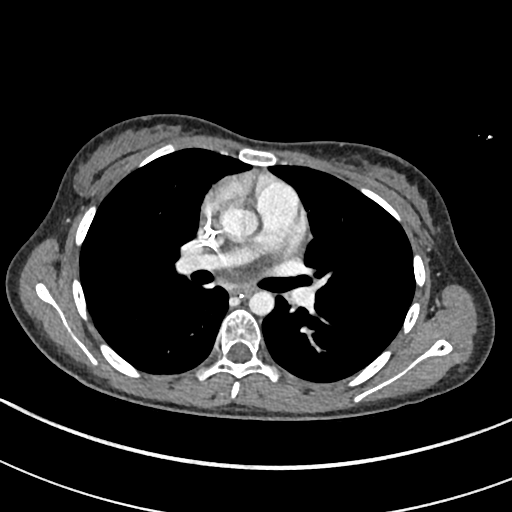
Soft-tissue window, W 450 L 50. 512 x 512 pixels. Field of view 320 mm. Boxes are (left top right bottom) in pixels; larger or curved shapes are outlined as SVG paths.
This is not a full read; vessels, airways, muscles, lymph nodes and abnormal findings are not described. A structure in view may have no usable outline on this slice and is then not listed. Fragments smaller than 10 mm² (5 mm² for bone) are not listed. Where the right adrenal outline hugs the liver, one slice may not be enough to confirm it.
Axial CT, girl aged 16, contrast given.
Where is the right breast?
Outline M152 124H182L187 126L191 132L152 143L120 157L93 177L83 195H78L74 191L72 187L74 170L96 145L118 131Z; area 10.9 cm².
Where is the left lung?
Outline M303 275L308 276L311 279V282L308 285H298L286 291H271L269 289H265L260 285V283L265 278H294Z; outline M274 166L310 168L348 184L397 221L411 248L415 287L401 326L374 359L334 381H311L295 375L274 360L264 339L262 323L274 309L277 296L287 303L290 314L304 308L328 325L329 322L317 313L314 305L316 293L333 273L330 270L317 277V270L304 262L306 249L314 238L308 220L309 211L298 192L271 171Z with a hole M302 325L315 331L312 337L324 352L318 353L307 337L299 332Z; area 80.2 cm².
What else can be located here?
- Vertebral canal: outline M237 343L244 344L249 349V356L247 360L241 363L234 362L229 357L230 348L233 344Z
- Right lung: outline M188 148L209 150L243 164L241 171L228 173L211 183L199 205L195 234L179 246V256L173 263L175 272L189 280L195 272L207 271L212 279L200 285L205 290L217 286L222 288L227 293V310L211 349L202 361L178 373H150L127 361L94 324L80 279V252L98 208L122 180L157 158Z; area 91.1 cm²
- Heart: outline M244 173H267L296 194L308 227V241L297 272L235 275L217 271L206 260L198 238L204 199L220 180Z; area 37.4 cm²
- Esophagus: (231 287 251 305)
- Left breast: outline M337 152L356 154L382 162L397 168L411 177L425 193L433 208L438 224L439 237L435 238L433 236L415 207L401 194L376 179L334 163L330 158Z; area 9.2 cm²
- Bone: outline M39 283L45 286L63 314L66 322L70 325V329L77 339L84 345L95 359L97 362L96 364L91 362L77 342L72 339L68 331L64 327V323L59 312L50 303L44 301L38 296L35 287Z; outline M75 280L79 283L83 293L86 314L85 318H83L80 315L74 301L72 285Z; outline M92 207L95 209L93 217L82 241L78 244L76 242L77 228L85 213Z; outline M102 345H106L128 363L136 371L138 375L136 377H132L116 369L104 357L101 350Z; outline M168 145H170L173 148L172 151L164 153L143 165H140L149 155L156 150Z; outline M236 310L246 312L254 319L259 330V341L255 356L263 365H273L276 367L278 375L275 381L258 371H252L241 377H237L227 371L210 374L202 380L196 376V371L201 364L205 362L210 364L216 363L224 356L222 351V336H219V334L225 319Z with a hole M239 340L246 344L253 354L252 358L244 364H235L225 357L230 346Z; (231 382 239 397); outline M244 149L270 153L275 158V162L273 164L265 166L255 165L246 162L239 157L240 152Z; outline M388 351L390 353L387 361L373 375L358 384H349L373 361L384 352Z; outline M439 339H444L452 347V349L448 353L444 355L428 356L420 360L393 381L369 393L358 401L354 400L355 397L361 393L389 380L404 371Z; outline M362 189L369 190L383 199L393 208L399 216V219H397L380 204L366 195L362 191Z; outline M415 303L419 305L418 316L410 330L405 332L404 322L406 316L410 308Z; outline M416 256H419L421 259L425 272V279L421 285L416 281L414 274V258Z
- Body surface (skin): outline M150 114L193 116L242 136L268 142L335 140L366 144L390 152L416 168L439 193L457 242L491 304L495 331L481 366L462 384L435 397L380 415L326 423L210 419L164 413L101 395L61 369L38 348L16 318L6 293L8 268L47 214L74 157L103 130Z